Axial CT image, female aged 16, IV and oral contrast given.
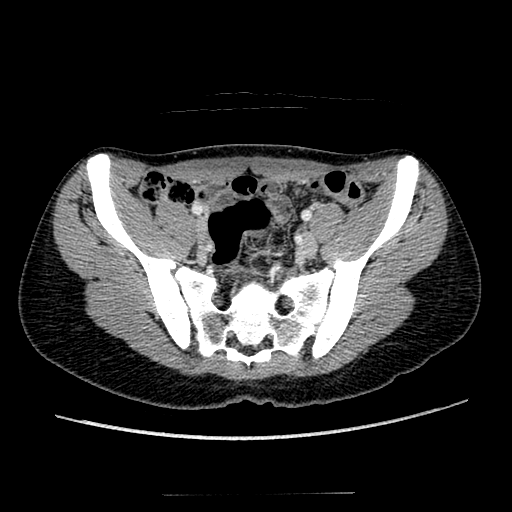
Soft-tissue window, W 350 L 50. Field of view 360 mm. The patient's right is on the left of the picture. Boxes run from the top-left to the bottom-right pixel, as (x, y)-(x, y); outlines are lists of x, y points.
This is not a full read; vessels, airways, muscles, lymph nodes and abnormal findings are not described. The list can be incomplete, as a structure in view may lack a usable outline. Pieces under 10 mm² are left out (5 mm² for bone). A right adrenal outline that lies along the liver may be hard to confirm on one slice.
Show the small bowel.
Outline (149, 168) (196, 184) (226, 181) (242, 174) (261, 180) (273, 178) (281, 183) (284, 193) (293, 205) (293, 212) (289, 219) (278, 224) (270, 203) (259, 194) (246, 195) (213, 207) (208, 206) (204, 201) (197, 200) (190, 208) (171, 201) (150, 203) (143, 200) (138, 192) (142, 176).
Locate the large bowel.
Outline (253, 196) (262, 199) (271, 211) (273, 221) (269, 233) (264, 236) (248, 236) (238, 258) (230, 266) (226, 268) (212, 267) (209, 262) (212, 243) (206, 228) (208, 213); outline (338, 168) (348, 170) (355, 174) (359, 178) (365, 190) (366, 197) (364, 201) (356, 207) (348, 207) (328, 195) (318, 191) (312, 191) (309, 188) (312, 183) (329, 170).
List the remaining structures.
- Bone: outline (98, 154) (106, 155) (110, 162) (110, 195) (118, 219) (142, 253) (171, 259) (175, 263) (170, 270) (172, 276) (179, 268) (186, 267) (213, 279) (215, 286) (211, 302) (221, 312) (229, 308) (235, 296) (253, 284) (274, 295) (274, 309) (280, 316) (287, 316) (294, 309) (293, 300) (282, 291) (287, 281) (325, 268) (334, 273) (333, 265) (338, 259) (353, 261) (369, 249) (388, 218) (399, 161) (407, 156) (414, 158) (418, 174) (404, 222) (365, 262) (359, 275) (351, 316) (329, 350) (319, 357) (313, 355) (314, 332) (304, 339) (295, 354) (291, 354) (274, 349) (272, 333) (265, 334) (257, 343) (243, 343) (232, 329) (228, 330) (224, 336) (226, 348) (233, 348) (248, 357) (262, 350) (271, 350) (268, 360) (247, 364) (228, 359) (223, 348) (204, 355) (199, 349) (189, 307) (189, 343) (182, 348) (173, 339) (157, 312) (141, 262) (111, 236) (97, 217) (87, 164)
- Body surface (skin): outline (219, 144) (287, 144) (344, 154) (367, 154) (397, 148) (422, 158) (451, 196) (479, 266) (479, 307) (465, 334) (419, 368) (377, 391) (345, 401) (302, 408) (244, 401) (212, 410) (164, 409) (94, 387) (46, 360) (33, 347) (22, 327) (18, 290) (38, 223) (64, 175) (83, 156) (97, 148) (114, 147) (144, 154) (163, 154)